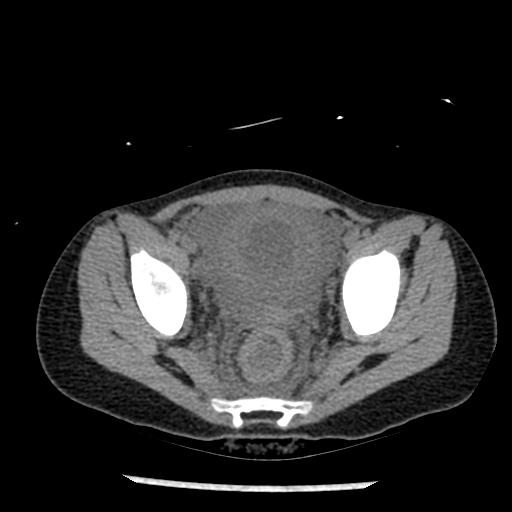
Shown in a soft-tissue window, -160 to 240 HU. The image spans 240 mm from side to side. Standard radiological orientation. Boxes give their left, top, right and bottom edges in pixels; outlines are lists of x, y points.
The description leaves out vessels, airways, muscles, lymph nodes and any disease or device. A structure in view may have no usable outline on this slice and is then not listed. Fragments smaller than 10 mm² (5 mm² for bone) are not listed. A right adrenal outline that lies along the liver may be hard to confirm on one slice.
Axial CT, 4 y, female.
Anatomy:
Urinary bladder at outline (268, 203) (284, 205) (306, 219) (316, 229) (321, 243) (314, 276) (299, 294) (285, 300) (258, 299) (239, 290) (227, 280) (218, 262) (220, 233) (227, 221) (242, 210). Rectum at outline (266, 326) (277, 328) (291, 338) (295, 349) (295, 361) (282, 380) (273, 384) (259, 385) (249, 381) (242, 374) (237, 363) (237, 353) (241, 342) (246, 336). Uterus and cervix at outline (257, 302) (269, 305) (294, 305) (298, 308) (298, 313) (296, 318) (290, 323) (275, 323) (267, 321) (261, 318) (254, 311) (254, 305). Bones at outline (142, 250) (174, 271) (184, 285) (186, 312) (180, 328) (171, 335) (163, 334) (152, 326) (138, 305) (132, 285) (131, 257); outline (216, 398) (233, 402) (243, 399) (256, 398) (280, 399) (287, 402) (301, 402) (305, 400) (310, 401) (313, 406) (311, 410) (306, 413) (295, 413) (284, 426) (278, 423) (278, 421) (284, 415) (282, 411) (261, 408) (252, 409) (249, 411) (241, 411) (239, 413) (241, 423) (236, 426) (233, 422) (233, 415) (230, 412) (217, 411) (214, 409) (212, 406) (212, 401); outline (384, 250) (396, 258) (399, 266) (399, 287) (394, 310) (384, 327) (374, 333) (361, 335) (353, 329) (344, 306) (342, 293) (345, 276) (356, 260) (376, 255). Skin surface: outline (250, 168) (297, 172) (364, 200) (428, 214) (448, 224) (467, 243) (487, 281) (497, 329) (489, 358) (471, 392) (460, 403) (382, 433) (351, 441) (328, 438) (303, 441) (278, 437) (215, 437) (195, 441) (91, 409) (67, 397) (48, 378) (36, 346) (36, 316) (46, 281) (72, 237) (91, 218) (116, 206) (157, 196) (216, 174).